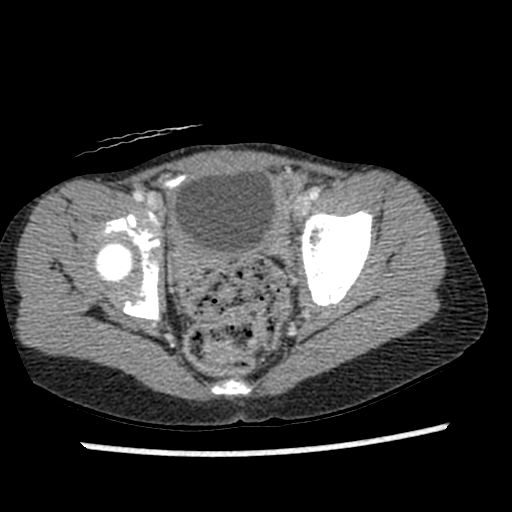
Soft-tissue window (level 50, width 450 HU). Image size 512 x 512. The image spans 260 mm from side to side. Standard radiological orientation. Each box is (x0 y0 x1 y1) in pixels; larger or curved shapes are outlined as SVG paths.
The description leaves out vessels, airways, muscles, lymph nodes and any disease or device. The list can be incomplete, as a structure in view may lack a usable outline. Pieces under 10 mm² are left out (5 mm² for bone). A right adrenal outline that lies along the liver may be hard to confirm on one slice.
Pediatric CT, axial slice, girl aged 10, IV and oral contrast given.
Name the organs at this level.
Right femoral head, small intestine, large intestine, urinary bladder and rectum.
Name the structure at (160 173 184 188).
Small intestine.
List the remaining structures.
Right femoral head: (96 243 130 281)
Large intestine: outline M283 169L298 170L307 179L290 210L293 257L286 262L273 260L286 272L290 309L277 347L273 351H265L254 319L229 316L199 321L190 318L181 306L170 258L174 246L214 259L235 258L266 248L282 220L283 202L276 175Z
Urinary bladder: outline M248 170L269 173L277 188L281 213L269 242L256 251L230 257L206 255L183 243L174 229L171 211L172 197L178 185L197 174Z
Rectum: outline M229 319L246 320L256 326L258 349L255 352V366L247 375L240 378L205 375L187 360L183 350L184 337L194 324Z
Other bones: outline M130 214L135 218V225L131 229L132 230L138 235L146 231L151 235L149 238L150 241L155 239L159 241V243L152 246L147 253V261L157 268L158 316L156 319L137 317L124 311L126 302L133 305L138 301H143L145 299L141 294L142 281L144 278L142 266L144 252L134 242L133 237L125 230H112L106 232V227L112 220L125 218Z; (212 380 249 393); outline M360 211L371 216L369 249L363 266L338 302L319 305L312 299L302 255V236L306 222L317 214L347 216Z
Skin surface: outline M236 143L279 144L335 160L380 166L404 176L430 193L451 220L483 285L487 317L476 341L451 362L381 397L347 411L308 420H277L215 428L152 425L82 407L42 388L22 359L1 300V231L28 202L69 178L128 168L181 147Z